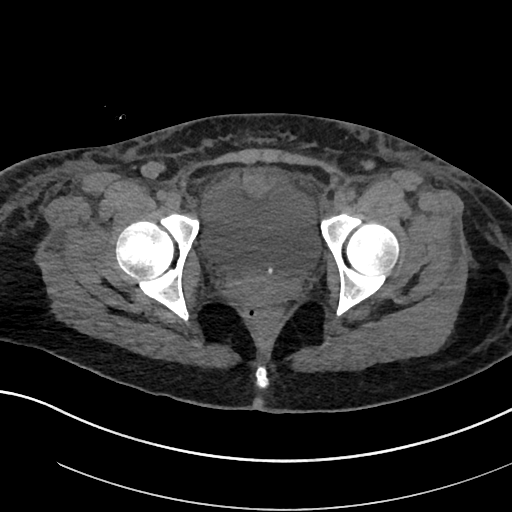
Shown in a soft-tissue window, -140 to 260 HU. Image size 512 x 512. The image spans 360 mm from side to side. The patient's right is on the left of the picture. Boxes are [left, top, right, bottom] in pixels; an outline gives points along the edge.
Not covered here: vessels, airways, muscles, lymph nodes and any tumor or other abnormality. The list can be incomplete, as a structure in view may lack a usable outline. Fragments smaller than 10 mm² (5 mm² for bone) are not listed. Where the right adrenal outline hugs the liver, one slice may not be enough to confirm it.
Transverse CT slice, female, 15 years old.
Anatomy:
- Head of the right femur: outline 136,221 150,221 157,224 168,233 173,243 174,253 171,264 163,273 152,279 138,280 131,277 121,270 116,260 115,246 119,234 125,227
- Bladder: outline 311,225 316,226 319,231 321,253 309,277 283,277 266,273 253,273 243,277 215,276 204,267 200,239 205,228 217,227 234,235 259,236 283,234; [240, 171, 278, 201]
- Uterus with cervix: [222, 274, 304, 306]
- Rectum: [242, 304, 284, 339]
- Head of the left femur: [346, 223, 399, 276]
- Remaining bones: outline 172,214 182,215 198,222 198,230 185,257 181,273 181,292 185,302 187,319 179,316 166,305 146,294 139,283 157,278 172,264 175,253 174,243 169,230 161,223 163,218; [257, 368, 266, 386]; outline 341,214 356,217 360,220 359,226 349,236 345,245 345,256 350,266 360,274 370,277 383,275 385,278 383,283 373,293 339,315 337,309 341,285 340,274 336,260 322,234 321,223 324,220
- Body surface (skin): outline 255,112 331,118 396,136 452,164 510,201 511,356 446,387 384,405 339,413 267,413 212,409 154,395 105,379 40,349 0,340 1,169 40,154 115,144 199,118